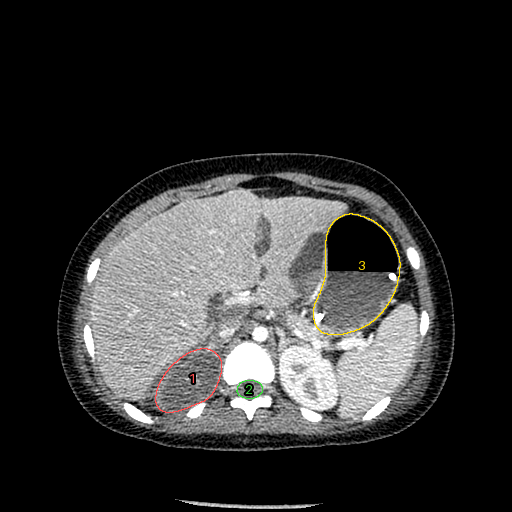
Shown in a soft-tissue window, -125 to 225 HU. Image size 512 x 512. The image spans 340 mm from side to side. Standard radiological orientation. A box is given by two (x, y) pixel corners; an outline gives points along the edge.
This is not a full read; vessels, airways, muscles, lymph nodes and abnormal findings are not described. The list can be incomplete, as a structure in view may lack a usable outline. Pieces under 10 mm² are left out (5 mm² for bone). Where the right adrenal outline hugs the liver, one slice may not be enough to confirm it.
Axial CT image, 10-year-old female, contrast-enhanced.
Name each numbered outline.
1: right kidney
2: spinal canal
3: stomach
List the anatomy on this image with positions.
Spinal canal: (236, 380)-(262, 398)
Liver: outline (237, 190) (246, 190) (266, 199) (310, 197) (340, 202) (347, 208) (322, 231) (312, 233) (301, 247) (289, 270) (297, 291) (289, 305) (281, 309) (262, 305) (256, 300) (253, 287) (215, 294) (207, 312) (210, 335) (171, 360) (159, 372) (143, 398) (131, 400) (120, 396) (102, 374) (93, 332) (93, 292) (105, 258) (125, 236) (163, 212) (191, 199)
Spleen: outline (401, 304) (410, 304) (417, 319) (416, 342) (405, 371) (386, 396) (364, 411) (342, 419) (338, 415) (340, 391) (336, 376) (339, 357) (347, 351) (367, 348) (373, 342) (381, 322)
Stomach: outline (349, 213) (369, 218) (387, 232) (399, 256) (399, 276) (390, 301) (373, 321) (347, 333) (327, 334) (316, 327) (313, 319) (314, 303) (325, 276) (326, 234) (335, 219)
Pancreas: outline (289, 309) (298, 312) (316, 330) (323, 334) (325, 338) (316, 339) (310, 337) (298, 329) (288, 320) (285, 315) (285, 311)
Left adrenal gland: outline (276, 328) (282, 329) (287, 336) (303, 340) (307, 344) (290, 342) (285, 345) (280, 351) (278, 351) (277, 348) (279, 341) (279, 333)
Right kidney: outline (200, 348) (214, 351) (221, 360) (221, 373) (214, 391) (204, 401) (187, 408) (173, 412) (160, 410) (156, 405) (155, 395) (163, 375) (180, 357)
Left kidney: outline (291, 345) (311, 348) (331, 363) (337, 387) (337, 401) (334, 406) (323, 410) (311, 409) (299, 404) (288, 395) (280, 379) (279, 363) (282, 352)
Bones: (83, 326)-(94, 355); (87, 259)-(99, 281); outline (125, 404) (132, 405) (146, 415) (151, 421) (148, 423) (133, 418) (124, 408); (188, 403)-(204, 418); (223, 342)-(274, 384); outline (266, 396) (269, 397) (270, 404) (267, 407) (258, 407) (250, 419) (247, 417) (246, 413) (241, 408) (233, 407) (230, 404) (231, 401) (237, 397) (241, 397) (249, 401) (257, 397); (301, 408)-(320, 422); outline (386, 397) (389, 398) (389, 402) (384, 409) (376, 416) (368, 420) (364, 419) (363, 417) (367, 411); (407, 248)-(419, 268); (419, 312)-(429, 334)
Skin surface: outline (266, 152) (324, 154) (359, 162) (387, 177) (413, 206) (441, 254) (453, 302) (453, 355) (439, 395) (420, 418) (402, 431) (351, 445) (268, 451) (184, 449) (130, 437) (105, 427) (77, 400) (66, 379) (58, 351) (56, 320) (60, 290) (76, 246) (116, 199) (158, 170) (189, 160)